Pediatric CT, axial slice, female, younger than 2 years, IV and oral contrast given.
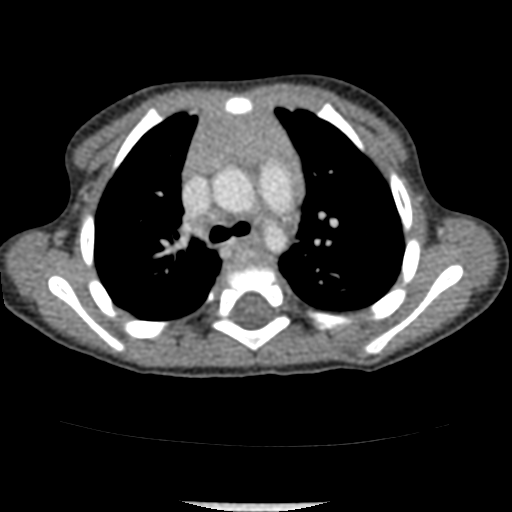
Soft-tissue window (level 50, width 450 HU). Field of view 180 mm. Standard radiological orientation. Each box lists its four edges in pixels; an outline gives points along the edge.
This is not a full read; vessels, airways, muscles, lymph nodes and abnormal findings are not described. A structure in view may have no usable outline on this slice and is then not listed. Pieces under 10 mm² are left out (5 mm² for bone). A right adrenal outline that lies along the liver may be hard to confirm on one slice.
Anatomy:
- Spinal canal: left=233, top=295, right=271, bottom=327
- Right lung: outline (176, 114) (196, 119) (179, 172) (179, 200) (183, 211) (169, 238) (158, 239) (160, 249) (153, 252) (150, 259) (166, 258) (173, 263) (178, 254) (186, 253) (191, 242) (196, 240) (217, 255) (219, 269) (207, 295) (194, 309) (175, 317) (144, 319) (118, 305) (100, 277) (95, 256) (96, 215) (108, 184) (132, 149) (150, 130)
- Left lung: outline (279, 109) (290, 113) (309, 112) (330, 124) (364, 156) (387, 186) (399, 219) (403, 252) (394, 280) (371, 303) (359, 307) (312, 304) (293, 289) (280, 268) (282, 256) (301, 242) (298, 233) (308, 186) (302, 156) (277, 114) with a hole (318, 209) (336, 216) (340, 226) (333, 230) (325, 222) (318, 221) (315, 217) with a hole (320, 236) (330, 237) (334, 243) (330, 248) (316, 248) (311, 241)
- Thymus: outline (256, 113) (268, 114) (277, 120) (299, 162) (296, 168) (291, 169) (277, 159) (251, 163) (229, 160) (207, 171) (187, 176) (183, 174) (196, 128) (203, 118)
- Esophagus: left=235, top=238, right=251, bottom=250
- Skeleton: outline (52, 276) (59, 276) (68, 283) (85, 312) (101, 328) (117, 340) (122, 345) (122, 349) (117, 350) (111, 346) (69, 304) (59, 298) (50, 290) (48, 281); left=80, top=219, right=93, bottom=264; left=90, top=281, right=114, bottom=316; outline (151, 109) (155, 110) (161, 118) (161, 120) (147, 129) (132, 145) (120, 162) (117, 165) (115, 165) (114, 163) (116, 156) (126, 138); left=127, top=321, right=162, bottom=338; outline (279, 317) (286, 318) (289, 321) (287, 325) (255, 349) (249, 347) (227, 333) (217, 329) (214, 326) (214, 324) (217, 322) (226, 321) (235, 324) (244, 330) (253, 331) (263, 328); outline (252, 269) (272, 272) (274, 276) (272, 284) (275, 284) (279, 287) (282, 295) (281, 302) (274, 306) (258, 291) (249, 290) (245, 291) (238, 297) (226, 314) (222, 314) (220, 312) (221, 296) (225, 289) (232, 287) (232, 277) (236, 273) (244, 273) (247, 270); left=226, top=97, right=251, bottom=113; left=315, top=314, right=341, bottom=326; outline (326, 104) (329, 104) (351, 127) (361, 142) (361, 147) (359, 147) (339, 127) (318, 115) (318, 113); outline (452, 265) (459, 265) (461, 267) (462, 274) (460, 278) (455, 283) (441, 291) (413, 320) (394, 334) (379, 351) (369, 352) (366, 347) (375, 339) (407, 318) (423, 301) (440, 274); left=374, top=289, right=404, bottom=318; left=391, top=176, right=412, bottom=227; left=403, top=241, right=419, bottom=281
- Outer skin contour: outline (286, 74) (334, 78) (352, 84) (381, 101) (408, 132) (432, 192) (449, 207) (487, 223) (510, 243) (510, 282) (479, 315) (433, 345) (375, 369) (192, 378) (133, 371) (80, 353) (47, 337) (1, 303) (1, 240) (47, 221) (62, 207) (67, 194) (67, 151) (74, 135) (89, 119) (129, 94) (159, 84)